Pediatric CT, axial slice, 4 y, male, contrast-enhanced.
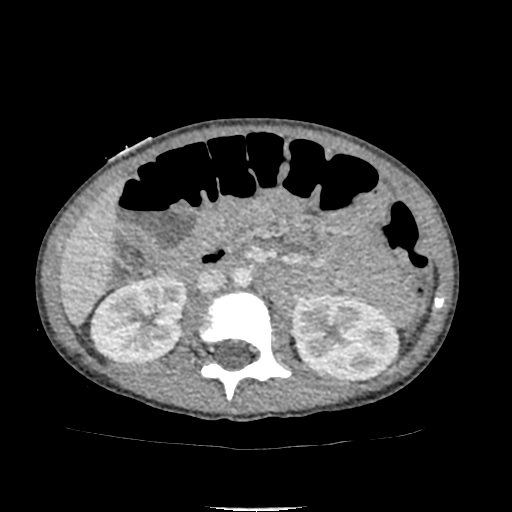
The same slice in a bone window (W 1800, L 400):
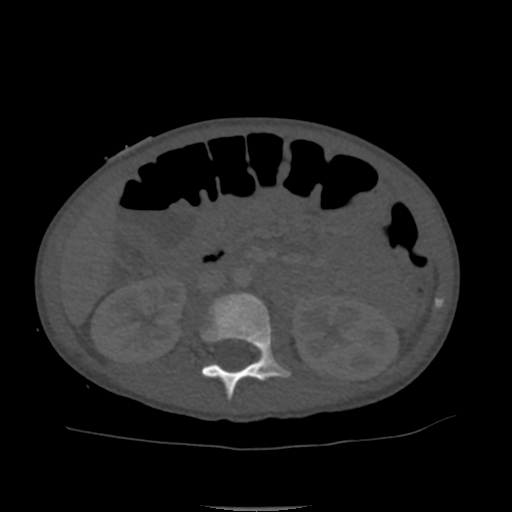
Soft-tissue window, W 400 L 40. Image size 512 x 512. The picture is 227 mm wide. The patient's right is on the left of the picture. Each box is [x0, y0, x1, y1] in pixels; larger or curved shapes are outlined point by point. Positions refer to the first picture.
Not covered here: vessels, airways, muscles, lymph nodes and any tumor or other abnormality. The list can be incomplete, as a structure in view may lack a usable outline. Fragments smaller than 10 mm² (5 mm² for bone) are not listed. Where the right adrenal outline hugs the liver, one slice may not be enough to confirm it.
Structures:
[{"structure": "liver", "location": ["outline 119,179 121,182 115,199 113,245 107,276 98,298 85,318 78,325 74,325 64,312 61,297 64,248 83,214 107,187"]},
{"structure": "spleen", "location": ["[419, 297, 426, 316]"]},
{"structure": "duodenum", "location": ["outline 202,244 216,244 233,250 245,257 248,260 248,263 238,264 222,271 214,269 207,270 191,281 182,280 167,271 166,266 172,257 187,248"]},
{"structure": "small intestine", "location": ["outline 382,184 392,197 377,226 377,235 397,259 417,295 418,307 412,327 399,327 368,303 342,293 298,294 287,305 276,303 257,291 253,282 254,267 265,263 268,257 275,257 275,251 255,245 241,251 217,242 191,242 203,211 224,200 247,201 262,192 278,190 296,200 312,202 323,214 334,214 351,209 360,198"]},
{"structure": "large intestine", "location": ["outline 249,130 311,138 332,148 357,154 375,166 379,183 350,207 327,213 320,210 314,201 294,197 280,189 263,189 249,198 226,197 201,211 194,234 177,251 133,281 108,287 115,249 117,200 125,179 141,162 168,148", "outline 396,199 403,200 410,206 431,257 431,278 427,289 421,296 413,286 398,257 380,236 380,224 390,204"]},
{"structure": "right kidney", "location": ["outline 154,277 173,278 185,288 185,301 177,322 180,327 177,341 162,355 142,361 121,361 101,353 91,336 92,319 99,306 116,290"]},
{"structure": "left kidney", "location": ["outline 328,295 358,300 394,327 398,349 381,371 364,379 341,379 314,369 301,357 293,330 294,310 304,300"]},
{"structure": "bones", "location": ["outline 241,292 254,295 265,306 271,328 271,354 290,374 287,377 271,376 264,380 244,377 237,382 231,398 228,399 224,383 218,377 204,376 201,369 205,365 215,363 224,370 237,371 257,361 261,353 244,339 224,338 207,341 201,334 212,324 208,318 212,317 209,308 214,300", "[435, 298, 443, 307]"]},
{"structure": "skin surface", "location": ["outline 282,120 331,128 366,142 411,170 437,201 455,245 458,292 448,331 428,364 406,385 371,403 304,416 251,421 204,419 159,409 106,389 70,365 44,329 36,300 35,279 43,238 70,196 112,157 142,141 206,122"]}]